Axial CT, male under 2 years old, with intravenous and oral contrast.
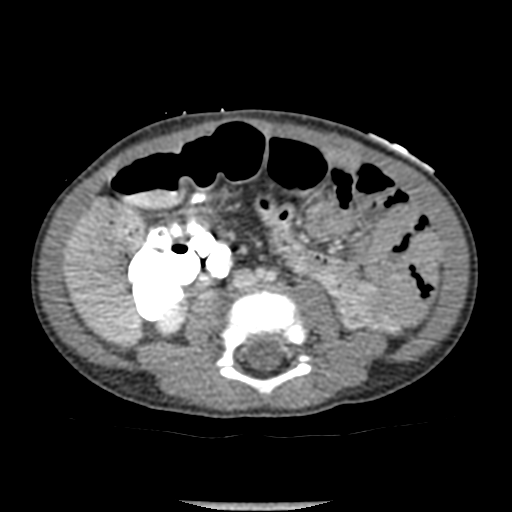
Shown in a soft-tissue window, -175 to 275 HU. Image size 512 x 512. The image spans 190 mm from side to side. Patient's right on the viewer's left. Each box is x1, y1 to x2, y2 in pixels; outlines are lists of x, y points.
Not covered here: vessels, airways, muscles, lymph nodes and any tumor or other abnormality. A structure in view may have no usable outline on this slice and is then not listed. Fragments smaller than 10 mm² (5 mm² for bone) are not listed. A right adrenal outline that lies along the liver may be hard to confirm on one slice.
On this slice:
[{"structure": "liver", "location": ["outline [82, 214, 86, 217, 91, 256, 98, 275, 108, 284, 123, 289, 131, 298, 137, 312, 141, 339, 132, 347, 117, 347, 96, 335, 82, 319, 70, 297, 62, 258, 70, 232]"]},
{"structure": "large intestine", "location": ["outline [233, 119, 251, 122, 273, 136, 295, 138, 320, 147, 329, 160, 324, 180, 310, 193, 298, 194, 260, 175, 246, 183, 221, 182, 209, 189, 192, 188, 184, 200, 173, 207, 139, 209, 144, 234, 125, 265, 126, 283, 120, 286, 104, 279, 94, 260, 87, 212, 111, 176, 140, 156, 176, 146]", "outline [260, 194, 272, 196, 278, 206, 289, 202, 294, 209, 291, 230, 295, 238, 308, 249, 334, 258, 344, 274, 369, 294, 373, 308, 382, 316, 395, 321, 400, 326, 400, 332, 386, 334, 366, 327, 346, 330, 327, 289, 312, 277, 294, 273, 274, 252, 270, 231, 254, 206, 254, 200]"]},
{"structure": "small intestine", "location": ["outline [194, 194, 205, 195, 214, 203, 239, 246, 239, 255, 226, 277, 177, 299, 155, 321, 148, 322, 136, 306, 128, 266, 150, 228, 179, 211]", "outline [340, 151, 366, 158, 385, 169, 418, 201, 435, 227, 442, 252, 440, 282, 432, 306, 412, 327, 405, 326, 377, 307, 372, 293, 346, 271, 339, 243, 317, 241, 306, 233, 302, 225, 301, 210, 305, 200, 324, 185, 333, 160]"]},
{"structure": "right kidney", "location": ["x1=156 y1=302 x2=185 y2=336"]},
{"structure": "bones", "location": ["outline [264, 290, 284, 295, 292, 302, 295, 306, 294, 318, 301, 326, 304, 337, 299, 343, 294, 343, 284, 335, 286, 331, 281, 328, 271, 332, 262, 330, 258, 333, 250, 333, 231, 350, 231, 366, 241, 374, 262, 382, 267, 382, 295, 368, 301, 362, 301, 356, 308, 358, 305, 362, 311, 367, 306, 374, 287, 379, 269, 391, 262, 391, 244, 381, 223, 376, 220, 373, 222, 367, 217, 364, 227, 350, 222, 334, 229, 325, 234, 303, 244, 296, 261, 293]"]},
{"structure": "skin surface", "location": ["outline [268, 111, 314, 116, 368, 132, 405, 149, 441, 180, 467, 220, 477, 258, 473, 307, 458, 341, 434, 368, 393, 393, 295, 417, 210, 418, 171, 413, 126, 401, 95, 385, 59, 353, 45, 333, 34, 308, 32, 256, 38, 232, 52, 204, 96, 159, 150, 124, 188, 114, 237, 116]"]}]